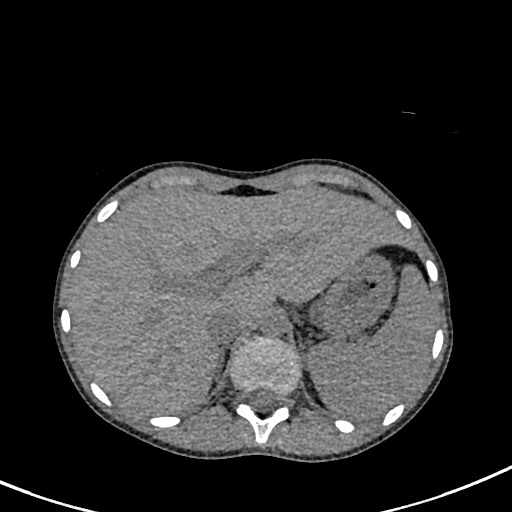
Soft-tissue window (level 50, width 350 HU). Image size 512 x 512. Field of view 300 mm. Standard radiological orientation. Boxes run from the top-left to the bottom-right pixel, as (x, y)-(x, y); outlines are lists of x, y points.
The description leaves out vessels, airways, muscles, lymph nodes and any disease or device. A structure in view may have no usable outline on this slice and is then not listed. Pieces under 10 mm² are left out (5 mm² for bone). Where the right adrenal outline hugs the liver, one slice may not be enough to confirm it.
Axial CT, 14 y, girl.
Structures:
[{"structure": "spinal canal", "location": ["outline (262, 385) (274, 388) (279, 395) (279, 403) (277, 407) (269, 413) (260, 413) (255, 411) (248, 403) (248, 395) (250, 391) (254, 387)"]},
{"structure": "liver", "location": ["outline (303, 186) (352, 194) (381, 206) (397, 220) (414, 250) (395, 243) (378, 245) (346, 266) (305, 303) (297, 304) (277, 297) (231, 342) (222, 345) (207, 393) (194, 411) (182, 415) (137, 416) (119, 408) (84, 370) (71, 337) (70, 281) (93, 232) (126, 201) (151, 190) (179, 187) (217, 196) (249, 197) (273, 195)"]},
{"structure": "spleen", "location": ["outline (406, 264) (420, 271) (433, 309) (435, 329) (426, 374) (406, 399) (376, 419) (361, 420) (339, 415) (329, 409) (320, 397) (309, 372) (308, 350) (322, 341) (359, 342) (378, 331) (394, 309) (401, 271)"]},
{"structure": "stomach", "location": ["outline (370, 254) (384, 257) (392, 267) (393, 289) (385, 309) (372, 324) (353, 336) (336, 338) (326, 335) (319, 329) (315, 320) (316, 309) (322, 297) (347, 268)"]},
{"structure": "right adrenal gland", "location": ["(213, 346)-(225, 383)"]},
{"structure": "left adrenal gland", "location": ["(295, 329)-(307, 371)"]},
{"structure": "skeleton", "location": ["(61, 310)-(70, 331)", "(71, 251)-(80, 267)", "(91, 383)-(109, 404)", "(97, 202)-(116, 221)", "(151, 416)-(179, 427)", "outline (241, 404) (248, 406) (254, 415) (260, 420) (270, 418) (277, 410) (284, 407) (287, 409) (288, 415) (285, 419) (279, 421) (271, 429) (265, 441) (259, 442) (256, 440) (256, 433) (253, 426) (245, 417) (240, 415) (237, 411)", "(335, 420)-(353, 432)", "(384, 405)-(403, 424)", "(396, 210)-(410, 228)", "(426, 261)-(437, 280)", "(432, 330)-(443, 357)"]},
{"structure": "outer skin contour", "location": ["outline (310, 158) (345, 162) (375, 178) (414, 215) (441, 259) (449, 292) (453, 338) (443, 375) (424, 405) (399, 430) (378, 444) (350, 457) (317, 463) (266, 455) (221, 459) (187, 457) (146, 443) (98, 415) (80, 395) (68, 374) (58, 350) (52, 321) (60, 262) (89, 211) (124, 177) (159, 162) (197, 162) (233, 170) (261, 170)"]}]